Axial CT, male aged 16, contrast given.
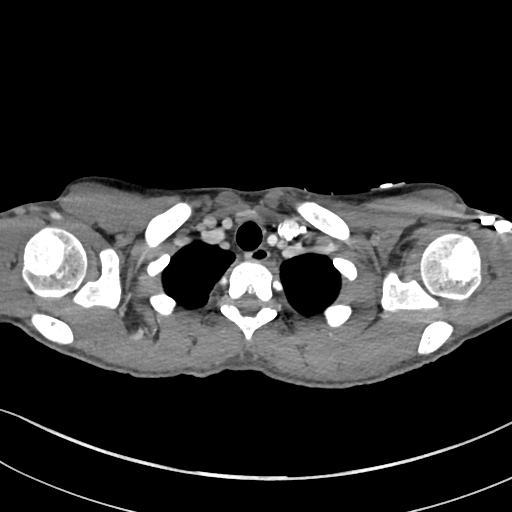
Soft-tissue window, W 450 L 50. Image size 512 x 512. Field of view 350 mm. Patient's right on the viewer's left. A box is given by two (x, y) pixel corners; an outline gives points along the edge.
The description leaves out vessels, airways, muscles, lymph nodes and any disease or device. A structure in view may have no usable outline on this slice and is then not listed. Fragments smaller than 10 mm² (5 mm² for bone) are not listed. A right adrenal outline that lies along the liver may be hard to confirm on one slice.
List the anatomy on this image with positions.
| Structure | Location |
|---|---|
| Vertebral canal | outline (246, 294) (253, 295) (257, 297) (260, 301) (260, 307) (257, 312) (252, 314) (245, 314) (239, 310) (239, 298) |
| Right lung | outline (194, 242) (202, 242) (227, 250) (232, 253) (233, 260) (209, 290) (207, 300) (198, 307) (187, 307) (181, 305) (166, 292) (162, 275) (172, 257) (179, 250) |
| Left lung | outline (303, 254) (326, 256) (339, 273) (340, 279) (339, 290) (335, 298) (321, 311) (311, 315) (305, 315) (292, 306) (280, 278) (282, 263) |
| Esophagus | outline (262, 246) (267, 248) (270, 253) (269, 257) (266, 260) (252, 261) (243, 258) (244, 252) (250, 252) |
| Bone | outline (45, 228) (56, 228) (71, 234) (85, 252) (86, 265) (80, 283) (59, 297) (38, 295) (23, 276) (26, 245) (32, 237); outline (35, 314) (43, 314) (62, 321) (71, 330) (73, 339) (69, 343) (62, 343) (46, 337) (38, 330) (32, 322) (32, 318); outline (108, 249) (113, 250) (118, 257) (120, 287) (119, 301) (113, 308) (103, 305) (84, 307) (76, 303) (74, 301) (74, 297) (89, 281) (94, 282) (100, 277) (102, 274) (100, 253); outline (178, 203) (186, 204) (190, 209) (190, 214) (167, 237) (156, 246) (150, 247) (146, 240) (145, 234) (148, 224) (157, 215) (167, 211); outline (164, 254) (167, 254) (169, 256) (169, 261) (160, 271) (155, 275) (151, 276) (147, 272) (149, 264); outline (162, 293) (174, 301) (174, 305) (171, 311) (166, 315) (161, 314) (156, 310) (150, 301) (152, 296); outline (225, 304) (228, 306) (234, 306) (242, 317) (247, 316) (253, 318) (265, 307) (274, 309) (276, 314) (272, 319) (257, 327) (253, 331) (251, 337) (247, 339) (240, 327) (222, 313) (220, 308); outline (244, 262) (258, 263) (270, 273) (271, 297) (268, 300) (264, 301) (260, 299) (253, 290) (250, 292) (247, 289) (236, 298) (230, 297) (228, 292) (230, 287) (230, 276) (234, 268); (274, 281)-(281, 289); outline (307, 202) (317, 204) (338, 216) (346, 224) (348, 228) (349, 231) (347, 238) (344, 240) (323, 232) (304, 218) (298, 211) (298, 208) (302, 204); outline (334, 305) (344, 305) (348, 306) (350, 309) (350, 314) (346, 320) (338, 326) (331, 326) (328, 323) (325, 314) (326, 310); outline (337, 257) (347, 260) (353, 264) (356, 270) (356, 276) (352, 280) (345, 276) (334, 265) (333, 260); outline (390, 273) (394, 273) (403, 283) (414, 280) (429, 296) (437, 302) (437, 306) (426, 309) (385, 309) (381, 302) (383, 295) (383, 284) (384, 280); outline (435, 321) (443, 321) (450, 325) (452, 328) (451, 333) (434, 350) (426, 353) (420, 353) (418, 351) (418, 347) (422, 334) (424, 330); outline (446, 234) (458, 234) (469, 238) (479, 255) (479, 283) (463, 299) (454, 299) (432, 293) (422, 278) (421, 262) (425, 250) (434, 240) |
| Body surface (skin) | outline (90, 176) (115, 178) (154, 188) (263, 190) (292, 187) (321, 194) (353, 194) (394, 183) (425, 182) (445, 186) (473, 208) (510, 219) (511, 320) (420, 367) (374, 383) (344, 388) (297, 385) (249, 370) (227, 370) (205, 376) (140, 377) (92, 365) (44, 345) (13, 325) (0, 322) (1, 211) (49, 200) (72, 182) |